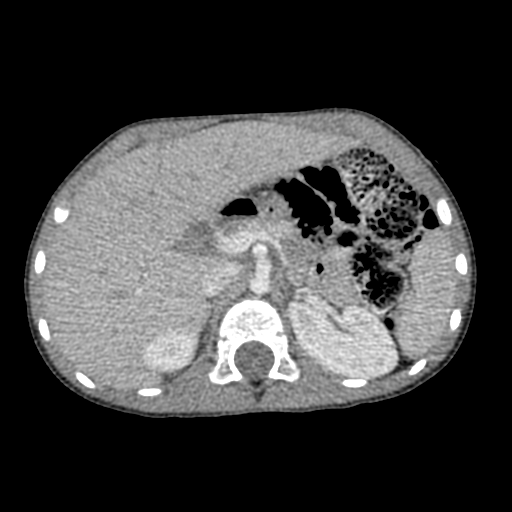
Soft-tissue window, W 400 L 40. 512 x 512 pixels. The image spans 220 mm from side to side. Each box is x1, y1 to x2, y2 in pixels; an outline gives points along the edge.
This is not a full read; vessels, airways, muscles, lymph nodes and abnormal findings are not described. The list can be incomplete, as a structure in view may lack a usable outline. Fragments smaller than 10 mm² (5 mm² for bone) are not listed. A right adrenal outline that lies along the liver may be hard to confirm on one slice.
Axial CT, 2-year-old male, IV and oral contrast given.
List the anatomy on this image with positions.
Spinal canal at x1=234 y1=341 x2=273 y2=377. The liver is at outline [242, 121, 350, 134, 361, 141, 342, 151, 255, 179, 226, 198, 206, 217, 193, 217, 181, 225, 169, 241, 173, 250, 227, 259, 199, 281, 208, 305, 203, 323, 197, 329, 177, 325, 162, 327, 145, 343, 140, 364, 160, 375, 161, 380, 155, 385, 122, 388, 92, 378, 76, 367, 57, 345, 43, 302, 44, 275, 50, 249, 76, 198, 96, 174, 133, 150, 221, 124]. Gallbladder: x1=176 y1=222 x2=216 y2=249. Spleen: outline [435, 231, 444, 232, 451, 241, 454, 266, 453, 299, 446, 323, 433, 345, 424, 354, 410, 357, 402, 350, 398, 341, 397, 319, 412, 290, 414, 251, 421, 240]. Pancreas at x1=226 y1=220 x2=272 y2=233. The duodenum is at x1=215 y1=189 x2=259 y2=223. Small intestine: outline [345, 228, 354, 229, 358, 235, 357, 241, 347, 249, 346, 269, 351, 291, 361, 303, 336, 305, 316, 285, 309, 283, 309, 280, 316, 272, 326, 250, 333, 244, 337, 233]. Large intestine: outline [356, 147, 373, 147, 381, 151, 425, 196, 440, 223, 439, 228, 423, 234, 411, 249, 408, 288, 396, 312, 393, 329, 388, 328, 361, 297, 352, 281, 348, 255, 361, 240, 361, 234, 355, 227, 338, 228, 331, 242, 324, 246, 313, 272, 300, 275, 294, 271, 285, 246, 266, 220, 260, 205, 258, 190, 263, 182]. Right kidney: x1=142 y1=327 x2=198 y2=371. The left kidney is at outline [293, 299, 323, 300, 340, 312, 349, 305, 369, 310, 383, 324, 395, 345, 395, 367, 378, 377, 360, 377, 327, 366, 297, 341, 288, 312]. The skeleton is at x1=35 y1=251 x2=45 y2=273; x1=39 y1=319 x2=49 y2=339; x1=54 y1=208 x2=68 y2=222; x1=76 y1=372 x2=94 y2=387; x1=139 y1=388 x2=160 y2=395; outline [244, 300, 259, 300, 275, 310, 286, 338, 287, 354, 298, 373, 292, 381, 269, 376, 274, 364, 274, 353, 268, 345, 256, 339, 241, 343, 234, 352, 234, 365, 241, 375, 240, 379, 225, 383, 216, 383, 210, 379, 209, 375, 218, 363, 219, 348, 216, 338, 222, 322, 229, 310]; x1=343 y1=379 x2=365 y2=387; x1=409 y1=359 x2=425 y2=374; x1=437 y1=200 x2=451 y2=224; x1=450 y1=310 x2=460 y2=329; x1=455 y1=254 x2=467 y2=274. Outer skin contour at outline [330, 107, 366, 112, 405, 136, 435, 166, 463, 215, 475, 256, 475, 300, 465, 335, 450, 360, 429, 379, 400, 395, 352, 407, 305, 412, 148, 417, 94, 403, 61, 382, 34, 342, 26, 311, 24, 272, 40, 216, 54, 191, 76, 164, 109, 135, 141, 120].